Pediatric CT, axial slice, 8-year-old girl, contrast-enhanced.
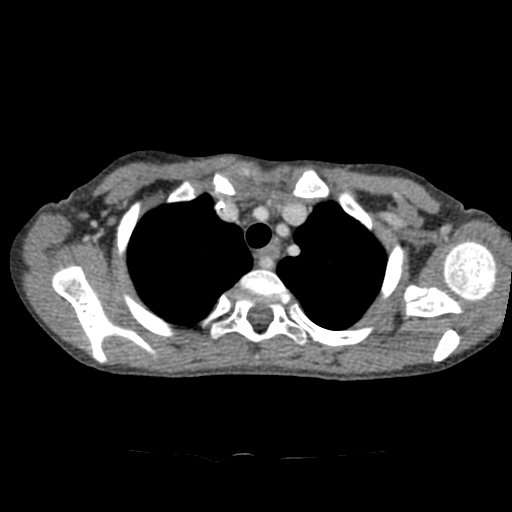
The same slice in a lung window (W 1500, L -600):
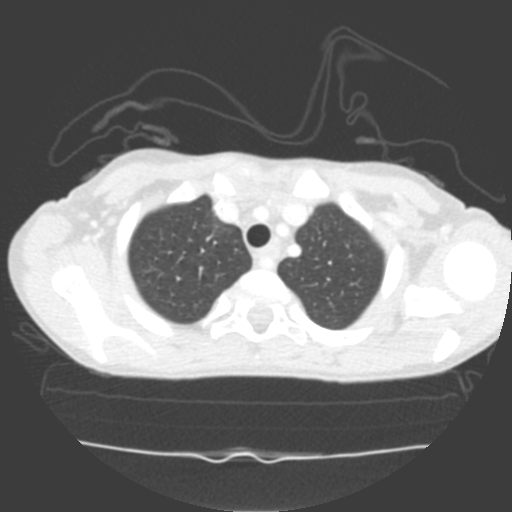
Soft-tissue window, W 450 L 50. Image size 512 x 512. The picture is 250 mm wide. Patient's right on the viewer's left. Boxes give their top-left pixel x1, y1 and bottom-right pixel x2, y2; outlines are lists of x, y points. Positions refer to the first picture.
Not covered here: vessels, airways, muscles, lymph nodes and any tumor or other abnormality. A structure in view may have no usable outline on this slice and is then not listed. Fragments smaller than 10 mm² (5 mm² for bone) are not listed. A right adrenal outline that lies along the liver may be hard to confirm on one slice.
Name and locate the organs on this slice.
| Organ or tissue | Where |
|---|---|
| Spinal canal | x1=248 y1=304 x2=272 y2=322 |
| Right lung | outline [203, 194, 211, 199, 211, 207, 221, 221, 240, 228, 251, 256, 251, 268, 220, 293, 204, 317, 194, 323, 174, 323, 158, 314, 140, 296, 128, 266, 128, 246, 136, 227, 149, 212, 167, 204, 191, 202] |
| Left lung | outline [326, 202, 335, 203, 364, 227, 385, 255, 379, 289, 360, 316, 343, 329, 329, 329, 315, 323, 276, 271, 281, 260, 300, 254, 302, 250, 294, 239, 295, 232, 319, 204] |
| Esophagus | x1=257 y1=241 x2=280 y2=257 |
| Bones | outline [71, 266, 80, 267, 107, 321, 114, 327, 134, 332, 152, 351, 125, 336, 113, 333, 104, 335, 101, 338, 100, 347, 105, 359, 99, 361, 93, 356, 91, 342, 80, 323, 74, 307, 52, 285, 53, 277, 56, 273]; outline [136, 204, 139, 207, 137, 219, 126, 243, 120, 250, 118, 247, 118, 228, 123, 217]; outline [126, 298, 131, 299, 158, 318, 165, 325, 169, 334, 164, 336, 154, 333, 140, 323, 133, 315]; x1=168 y1=182 x2=194 y2=201; x1=211 y1=295 x2=230 y2=317; outline [240, 300, 247, 300, 252, 304, 247, 310, 246, 320, 250, 324, 252, 331, 258, 336, 264, 335, 273, 321, 274, 312, 272, 306, 275, 304, 280, 305, 287, 319, 295, 324, 297, 322, 292, 317, 290, 310, 296, 304, 311, 322, 326, 330, 355, 331, 368, 329, 369, 331, 365, 337, 355, 343, 335, 346, 315, 340, 306, 330, 303, 331, 305, 333, 303, 343, 299, 343, 285, 333, 277, 333, 271, 337, 263, 337, 258, 340, 253, 340, 238, 331, 227, 331, 213, 337, 211, 333, 212, 326, 227, 320, 234, 312, 236, 302]; x1=214 y1=174 x2=233 y2=193; outline [257, 270, 265, 270, 271, 272, 277, 277, 283, 285, 285, 292, 289, 296, 289, 299, 285, 303, 282, 301, 282, 298, 279, 293, 265, 295, 254, 291, 248, 287, 245, 287, 242, 284, 242, 279, 246, 275]; x1=294 y1=170 x2=328 y2=198; outline [345, 193, 349, 195, 354, 202, 369, 216, 372, 222, 370, 227, 368, 227, 359, 219, 348, 213, 343, 208, 340, 202, 340, 197]; x1=383 y1=247 x2=402 y2=295; x1=404 y1=286 x2=460 y2=316; outline [450, 329, 457, 334, 459, 338, 458, 343, 444, 358, 436, 361, 433, 358, 436, 348, 443, 335]; x1=444 y1=242 x2=494 y2=299 |
| Skin surface | outline [143, 150, 184, 155, 234, 153, 275, 160, 380, 163, 418, 174, 510, 230, 510, 303, 499, 330, 482, 349, 440, 371, 372, 380, 341, 381, 280, 375, 150, 377, 110, 373, 78, 361, 43, 330, 21, 300, 10, 271, 12, 245, 25, 223, 42, 207, 67, 195, 116, 159] |